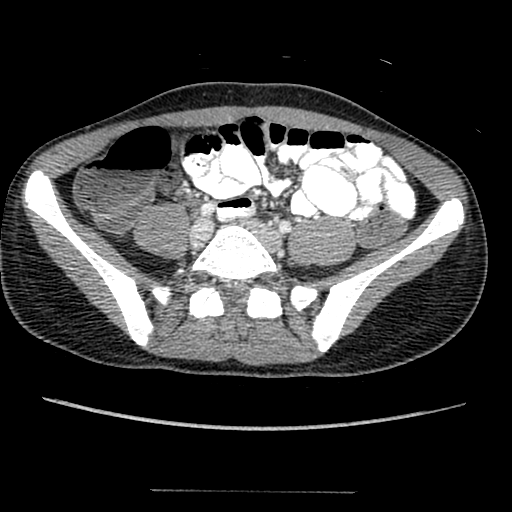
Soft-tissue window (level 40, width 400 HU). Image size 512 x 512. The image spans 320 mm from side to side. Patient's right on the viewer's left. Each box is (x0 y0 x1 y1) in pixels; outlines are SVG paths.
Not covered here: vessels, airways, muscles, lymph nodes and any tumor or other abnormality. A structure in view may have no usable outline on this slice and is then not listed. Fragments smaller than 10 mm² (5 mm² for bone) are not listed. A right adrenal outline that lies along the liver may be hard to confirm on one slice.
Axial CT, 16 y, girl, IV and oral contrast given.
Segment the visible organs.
Large intestine: outline M148 124L165 126L177 133L181 183L171 193L158 189L155 199L126 232H106L74 201V178L84 162L101 155L123 132Z; (357 204 407 248). The small intestine is at outline M247 115L296 127L340 130L372 140L398 162L411 184L415 198L413 215L407 218L385 203L376 204L360 220L323 211L310 217L295 215L290 211L292 186L274 197L264 186L255 185L246 191L257 206L255 215L235 221L218 219L212 202L186 174L180 143L190 132L210 130Z. The bones are at outline M38 170L48 178L60 211L75 234L102 259L135 282L136 291L144 303L152 326L144 345L132 338L116 299L98 271L61 232L27 206L26 185L30 176Z; (152 287 169 303); (190 287 223 318); outline M226 227L238 228L254 236L267 251L276 269L274 271H263L243 279L226 278L207 270L193 269L192 267L199 255Z; (247 287 281 318); (291 286 316 310); outline M453 198L461 203L463 210V221L457 229L406 254L379 273L364 288L352 306L337 338L325 351H321L312 332L316 317L324 306L330 288L399 253L424 231L443 204Z. Skin surface: outline M197 82H283L327 90L373 112L432 146L456 164L475 194L487 243L483 290L465 324L443 345L414 361L386 371L347 378L207 376L111 367L63 351L27 331L1 295L0 272L1 214L12 181L22 164L39 147L58 136L112 116L162 92Z.